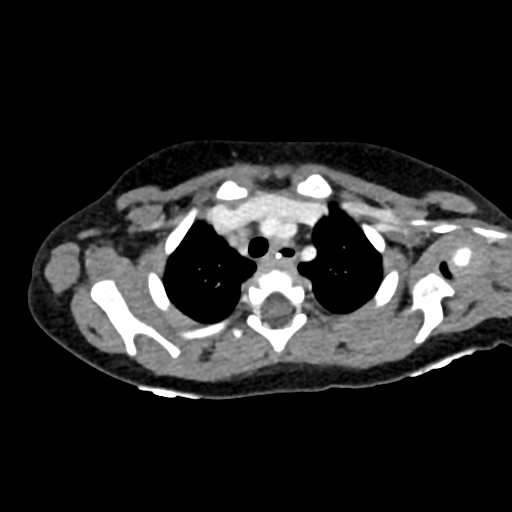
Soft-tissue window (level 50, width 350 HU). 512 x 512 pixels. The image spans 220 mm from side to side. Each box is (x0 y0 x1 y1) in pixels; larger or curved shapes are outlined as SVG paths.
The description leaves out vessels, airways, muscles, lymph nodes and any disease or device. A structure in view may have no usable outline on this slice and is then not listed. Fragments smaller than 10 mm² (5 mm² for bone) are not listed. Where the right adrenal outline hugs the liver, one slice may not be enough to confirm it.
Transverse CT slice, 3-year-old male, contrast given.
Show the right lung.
Outline M197 224L210 227L228 248L253 264L251 273L239 283L237 300L231 310L213 321H200L185 313L166 291L168 262L190 229Z.
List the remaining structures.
- Spinal canal: outline M274 293H279L283 295L292 306L291 312L287 320L279 325L269 324L262 312V305L265 299Z
- Esophagus: (268 243 294 261)
- Left lung: outline M334 198L381 254L384 266L383 278L373 297L348 314H335L324 309L315 299L310 283L298 271V264L315 254L310 240L311 230L327 211L328 202Z
- Skeleton: outline M104 280L113 282L128 311L134 318L153 329L179 350V353L175 357L152 336L141 332L135 333L132 338L135 353L131 354L128 352L122 336L111 322L106 312L91 296V290L94 285Z; (148 273 168 309); outline M192 211H195V214L186 232L178 244L170 252H166L165 245L169 236Z; (185 324 223 337); (217 181 246 199); outline M298 314H303L305 316L304 323L288 338L283 347L279 351H277L271 342L265 336L254 329L247 321L251 315H255L259 318L262 326L270 330H278L289 327L292 324L293 319Z; outline M273 270L285 273L290 278L292 287H301L303 290V298L298 304L294 303L281 291L278 290L271 291L258 304H253L250 301L249 289L251 287L258 289L260 287V283L258 280L259 278L262 275L268 274Z; outline M312 175L320 176L329 186L330 192L326 196L314 197L310 195H305L298 191V185Z; (363 225 384 251); (376 271 397 305); outline M432 273L442 279L453 290V293L451 295H445L439 300L442 311L441 321L430 330L422 341L417 342L415 339L424 324L425 313L421 308H412L414 304L413 291L415 286L423 278Z; (434 225 455 232); (454 248 470 265); (474 228 505 238)
- Outer skin contour: outline M210 138L370 142L428 162L472 186L511 217L510 346L474 353L425 373L376 386L227 399L182 398L152 393L114 378L70 353L40 327L29 306L30 273L42 242L60 222L99 196L145 156L178 142Z